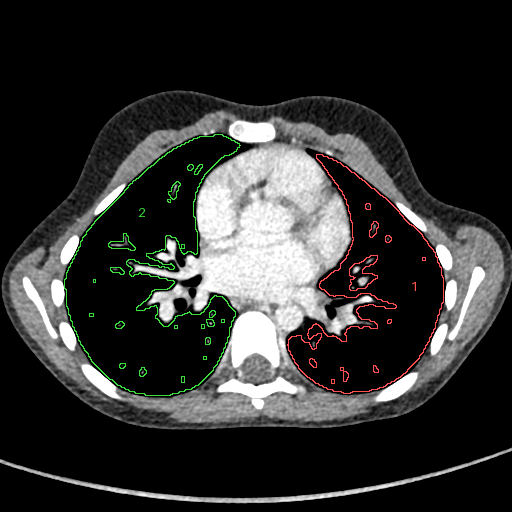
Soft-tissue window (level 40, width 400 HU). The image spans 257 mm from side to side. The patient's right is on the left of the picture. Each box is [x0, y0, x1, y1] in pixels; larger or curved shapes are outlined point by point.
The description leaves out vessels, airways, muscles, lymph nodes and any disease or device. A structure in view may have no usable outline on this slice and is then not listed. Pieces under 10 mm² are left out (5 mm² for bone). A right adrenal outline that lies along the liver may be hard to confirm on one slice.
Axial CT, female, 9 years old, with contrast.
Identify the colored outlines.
1: left lung
2: right lung
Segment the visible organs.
Vertebral canal at [240, 353, 272, 383]. Right lung at outline 214,134 222,134 240,145 204,175 195,193 193,215 197,253 188,251 183,254 176,239 167,235 164,250 146,255 163,264 171,263 173,269 133,259 126,263 132,268 129,272 132,276 140,272 174,281 167,289 153,290 137,310 156,305 155,317 167,326 175,316 189,311 199,314 214,295 222,296 235,311 229,336 217,364 198,385 170,395 135,393 109,379 80,344 66,306 66,272 86,231 133,180 173,148 193,138 with a hole 124,233 135,248 133,250 108,245 111,241 122,241. The left lung is at outline 316,154 340,162 385,197 422,234 441,267 443,302 423,352 400,377 369,391 343,393 315,383 298,368 288,350 288,339 296,335 301,335 315,348 321,334 310,339 307,335 315,323 328,336 345,341 344,333 350,326 377,327 373,321 358,316 356,309 359,306 396,306 369,293 356,297 333,296 319,287 321,280 340,267 353,238 346,200 with a hole 371,255 376,255 376,260 365,266 362,272 377,277 364,288 351,290 350,280 354,277 349,274 349,269. Heart: outline 275,143 288,144 306,153 333,186 345,209 348,241 340,257 309,284 277,299 255,299 223,289 206,272 201,258 197,204 202,186 218,167 240,154. The esophagus is at [230, 295, 261, 309]. Bone at outline 25,277 30,281 42,301 49,322 57,335 55,338 53,338 50,335 37,306 26,293 23,286 23,279; [51, 280, 64, 306]; [59, 322, 75, 349]; [60, 236, 78, 263]; outline 84,364 91,366 107,379 115,387 114,391 118,397 112,397 108,395 93,384 86,377 82,370 82,366; outline 122,184 123,188 117,196 104,209 98,213 95,213 95,209 101,201; outline 279,377 296,387 297,389 293,393 285,391 275,391 265,397 262,397 261,399 264,403 259,409 255,407 252,403 252,398 245,394 239,392 218,390 218,388 222,384 231,379 237,380 245,384 249,383 254,386 258,386 262,384 271,383; [229, 121, 275, 141]; [230, 311, 279, 367]; outline 410,373 415,373 417,375 416,378 414,382 403,393 397,397 388,400 379,401 376,399 382,391; outline 399,203 414,213 424,223 426,227 424,231 417,227 400,210 397,205; [431, 324, 447, 354]; [436, 245, 452, 269]; [445, 280, 456, 309]; outline 477,266 483,270 484,277 473,293 455,337 453,339 450,339 448,336 458,322 461,308 470,284 473,269. Body surface (skin) at outline 177,90 246,104 330,96 366,106 393,127 419,179 433,195 483,216 510,238 510,297 484,336 433,396 401,415 340,427 160,429 126,423 94,409 68,390 39,361 1,307 1,268 71,190 105,124 121,109 141,98.